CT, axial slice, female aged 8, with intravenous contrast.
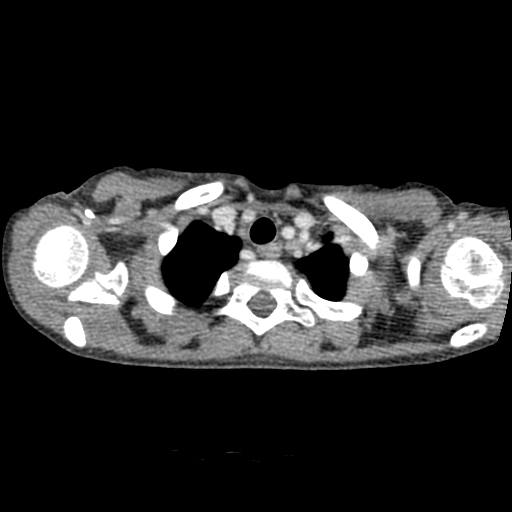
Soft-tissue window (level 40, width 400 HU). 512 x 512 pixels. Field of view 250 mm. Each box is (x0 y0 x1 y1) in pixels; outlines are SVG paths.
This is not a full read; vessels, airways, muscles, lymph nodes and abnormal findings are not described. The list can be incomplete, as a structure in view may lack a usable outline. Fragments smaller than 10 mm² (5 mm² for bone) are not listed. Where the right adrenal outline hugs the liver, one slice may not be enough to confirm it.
Structures:
[{"structure": "spinal canal", "location": ["(248 293 276 317)"]},
{"structure": "right lung", "location": ["outline M193 222H201L216 232L234 236L241 244L235 262L219 274L205 298L197 303H188L179 299L170 290L164 276V263L178 239Z"]},
{"structure": "left lung", "location": ["(298 244 347 299)"]},
{"structure": "esophagus", "location": ["(257 241 283 258)"]},
{"structure": "bones", "location": ["outline M60 226H69L78 231L83 237L87 245V263L83 272L75 280L62 286H51L36 275L33 265L34 250L39 239L46 232Z", "(64 316 85 346)", "outline M118 264H122L127 272V282L124 290L120 295H118L112 288L102 289L106 293L114 295L118 300V303L105 304L69 299L70 294L83 283L94 281L96 278V272L104 275L108 274Z", "(146 287 172 313)", "(158 230 177 254)", "(176 183 222 208)", "(216 272 229 294)", "outline M244 283L258 288L245 304L257 317L264 319L271 314L277 306V301L271 290L282 288L290 293L291 300L297 307L309 310L313 317V325H306L294 319H285L258 334L239 320L224 313H220V310L229 303L234 289Z", "outline M261 261L276 262L282 265L291 279L289 285L286 286L280 280L275 281L267 277H263L258 274L248 272L250 266L249 265L252 262Z", "outline M301 279L320 298L331 302H349L359 308V313L350 320H331L320 317L310 306L299 301L296 295V287Z", "outline M332 196L357 210L367 218L376 232V243L371 246L364 241L358 234L328 208L325 200L327 197Z", "(350 253 367 275)", "(407 257 420 285)", "outline M465 237L476 238L485 243L502 264V272L499 276L503 283L502 289L497 298L484 308L472 305L466 298L452 296L442 282V266L445 264L448 250L455 242Z", "(451 324 485 346)"]},
{"structure": "skin surface", "location": ["outline M115 167L225 172L268 187L293 183L395 185L417 182L432 186L456 200L499 208L510 215V303L497 335L488 345L429 364L352 370L179 369L124 365L76 355L37 331L13 305L1 284V229L16 212L33 202L69 190Z"]}]